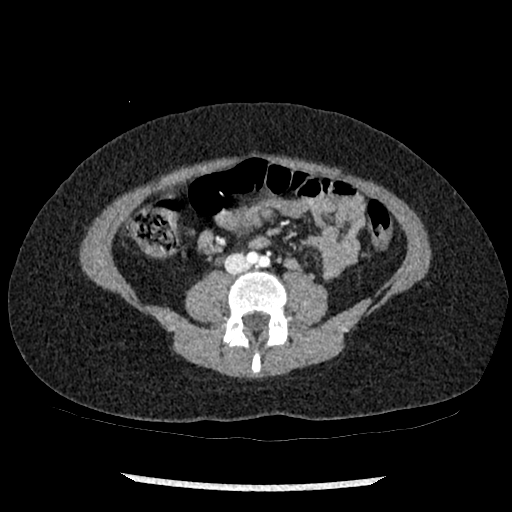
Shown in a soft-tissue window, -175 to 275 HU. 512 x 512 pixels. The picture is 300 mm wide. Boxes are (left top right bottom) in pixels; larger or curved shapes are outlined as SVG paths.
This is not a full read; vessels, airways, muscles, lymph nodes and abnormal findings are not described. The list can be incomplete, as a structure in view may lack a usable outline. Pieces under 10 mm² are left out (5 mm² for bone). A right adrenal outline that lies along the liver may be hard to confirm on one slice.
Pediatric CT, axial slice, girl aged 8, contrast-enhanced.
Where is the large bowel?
Outline M163 194L180 196L185 201V208L179 221L182 246L178 253L169 258H157L145 254L124 233V225L129 218L153 199Z; (366 198 393 253).
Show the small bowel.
Outline M254 155L289 168L346 180L365 196V228L360 235L358 260L338 278L325 281L321 275L320 254L303 244L304 238L318 232L308 212L298 218L270 219L258 231L273 243L264 249H253L248 246L247 233L222 229L189 206L186 189L191 179L227 168Z; (283 257 299 270).
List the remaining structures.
Bone: outline M254 273L272 276L284 289L286 300L282 306V312L287 320L286 339L282 344L268 345L270 315L254 309L241 316L242 332L247 339V347L242 345L231 346L223 338L226 332L225 325L231 315L228 296L231 287L238 278L250 276Z; (252 353 260 372)
Body surface (skin): outline M262 101L290 102L339 112L386 133L431 166L470 208L493 246L509 289L495 343L476 382L459 395L439 403L330 420L266 416L237 421L153 423L106 415L57 393L33 372L23 358L8 314L12 269L26 234L42 207L86 158L135 126L205 104Z